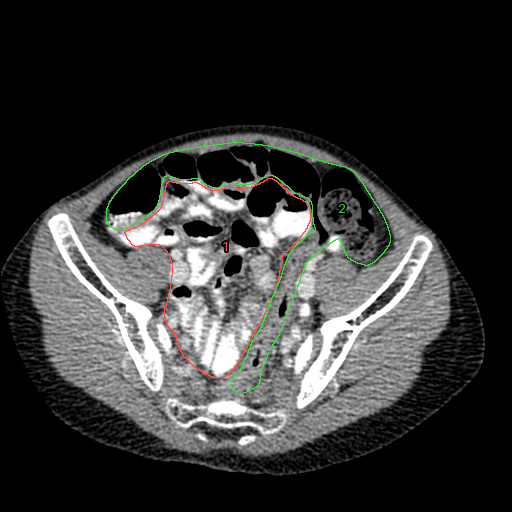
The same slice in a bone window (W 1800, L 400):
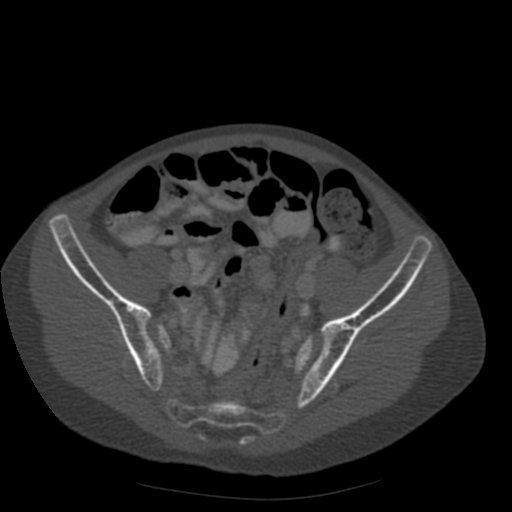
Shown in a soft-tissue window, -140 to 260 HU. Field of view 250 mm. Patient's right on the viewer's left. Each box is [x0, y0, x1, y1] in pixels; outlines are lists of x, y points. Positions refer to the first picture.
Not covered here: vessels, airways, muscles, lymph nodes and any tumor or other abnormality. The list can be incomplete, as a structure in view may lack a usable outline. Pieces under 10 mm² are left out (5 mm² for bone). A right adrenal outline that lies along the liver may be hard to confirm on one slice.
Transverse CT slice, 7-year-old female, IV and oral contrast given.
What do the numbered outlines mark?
1: small bowel
2: large bowel
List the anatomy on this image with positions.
[{"structure": "large bowel", "location": ["outline 230,142 278,147 350,168 379,208 390,234 387,248 368,265 348,258 338,238 306,263 285,321 259,374 260,381 256,387 243,393 232,389 231,378 239,372 262,325 288,254 315,229 311,202 272,175 251,184 226,183 218,188 206,185 198,178 178,179 167,175 162,180 157,206 146,217 124,229 113,228 106,221 106,208 113,195 149,161 177,150"], "area": "area 41.6 cm²"},
{"structure": "small bowel", "location": ["outline 267,178 276,180 291,194 305,201 310,210 310,221 294,245 283,252 270,303 239,361 227,375 212,377 183,356 174,332 166,324 164,308 172,274 167,252 158,244 134,246 124,232 140,225 160,208 168,181 197,182 208,189 219,190 224,187 246,188"], "area": "area 50.6 cm²"},
{"structure": "bone", "location": ["outline 60,213 67,215 83,248 105,279 123,296 149,310 151,316 146,323 146,331 159,353 162,376 156,391 149,389 127,353 128,349 121,338 113,312 76,277 60,253 48,223 53,216", "[157, 323, 170, 347]", "outline 171,400 179,400 185,406 197,403 205,405 223,401 235,402 266,416 281,411 283,412 284,420 274,431 270,432 261,432 253,425 218,426 202,419 194,419 190,422 189,426 184,427 172,412", "[241, 435, 256, 445]", "[296, 337, 312, 373]", "outline 418,235 426,237 432,246 410,288 391,309 361,329 332,378 315,398 303,406 297,399 298,389 322,350 324,337 320,328 328,320 353,311 374,294 398,266"]},
{"structure": "body surface (skin)", "location": ["outline 242,124 273,125 307,132 341,148 373,172 399,194 441,240 471,289 483,324 481,364 470,382 442,408 376,451 307,473 245,474 158,461 109,447 78,433 58,417 38,389 19,351 1,300 1,262 53,202 156,144 195,130"]}]